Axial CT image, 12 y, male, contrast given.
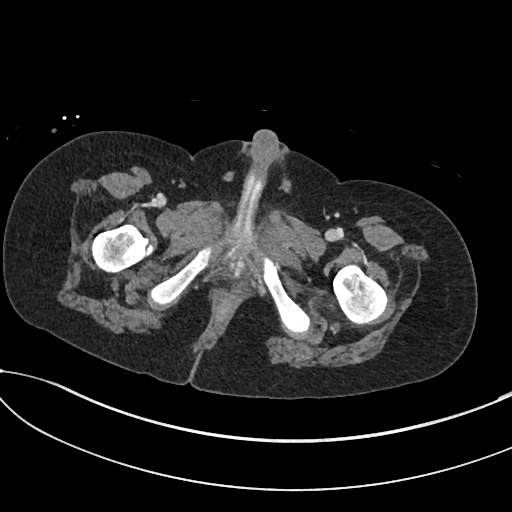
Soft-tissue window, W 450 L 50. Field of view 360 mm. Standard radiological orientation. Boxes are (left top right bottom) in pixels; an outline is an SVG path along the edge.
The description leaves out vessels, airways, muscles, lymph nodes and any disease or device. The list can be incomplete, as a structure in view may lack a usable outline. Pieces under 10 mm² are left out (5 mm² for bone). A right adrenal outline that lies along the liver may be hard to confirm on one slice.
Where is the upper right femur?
Outline M124 224H132L143 236L149 238L153 250L146 257L120 271H105L98 266L92 256V242L99 233L115 229Z.
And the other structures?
- Upper left femur: outline M349 264L357 265L368 277L379 284L387 295L385 310L368 323L357 324L347 318L332 288V281L338 271L343 266Z
- Remaining bones: outline M208 249L209 254L207 257L206 264L173 299L165 303H160L154 300L151 294L152 290L155 287L176 275L190 263L201 251Z; outline M266 258L275 266L277 277L287 296L308 317L309 324L307 329L304 331H292L283 322L276 302L264 279V264Z
- Body surface (skin): outline M106 130L146 134L193 152L221 142L245 140L266 130L343 180L383 182L430 201L458 230L473 266L477 311L464 350L437 375L391 389L320 399L234 397L167 383L124 369L28 323L13 308L1 279V235L16 193L30 171L56 148L83 134Z